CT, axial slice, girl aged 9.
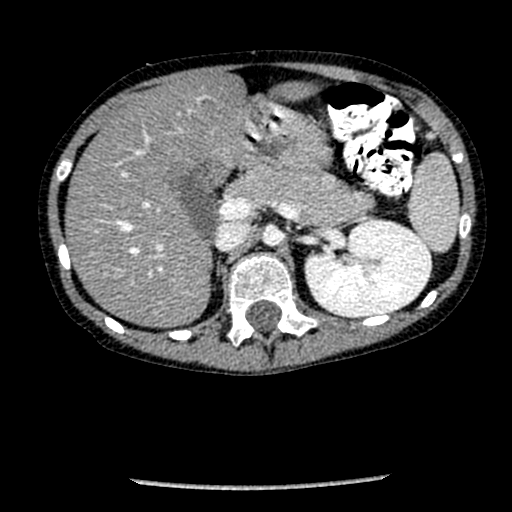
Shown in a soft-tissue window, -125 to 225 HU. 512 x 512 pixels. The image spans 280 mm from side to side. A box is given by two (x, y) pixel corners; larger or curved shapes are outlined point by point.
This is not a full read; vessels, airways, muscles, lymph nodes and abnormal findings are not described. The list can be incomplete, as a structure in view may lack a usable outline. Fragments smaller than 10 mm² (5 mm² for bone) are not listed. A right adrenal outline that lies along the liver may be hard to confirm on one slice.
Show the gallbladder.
Outline (181, 160) (192, 162) (200, 167) (213, 193) (218, 211) (218, 227) (216, 236) (210, 244) (205, 243) (193, 230) (168, 189) (168, 171) (176, 162).
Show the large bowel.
Outline (349, 80) (362, 82) (393, 96) (413, 120) (415, 147) (411, 184) (402, 195) (386, 196) (368, 189) (351, 175) (344, 163) (342, 146) (330, 125) (327, 96) (335, 84).
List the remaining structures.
- Liver: outline (216, 72) (240, 76) (249, 96) (262, 94) (271, 86) (287, 81) (314, 82) (323, 87) (295, 100) (260, 97) (252, 101) (244, 115) (231, 170) (216, 187) (202, 166) (192, 159) (179, 158) (169, 165) (165, 173) (169, 197) (211, 253) (209, 295) (199, 316) (187, 323) (171, 327) (134, 323) (97, 302) (74, 268) (65, 227) (70, 182) (90, 141) (128, 100) (180, 78)
- Right adrenal: (217, 256)-(220, 276)
- Pancreas: outline (262, 165) (329, 173) (353, 190) (370, 193) (375, 199) (375, 205) (368, 213) (354, 219) (332, 225) (315, 225) (299, 221) (300, 208) (287, 201) (278, 200) (261, 205) (242, 196) (224, 198) (223, 192) (233, 180) (249, 168)
- Stomach: outline (259, 99) (297, 112) (316, 123) (331, 148) (332, 157) (328, 166) (315, 171) (267, 163) (237, 166) (235, 159) (246, 117) (252, 104)
- Vertebral canal: outline (259, 301) (272, 302) (280, 310) (279, 320) (275, 325) (268, 329) (258, 329) (252, 326) (247, 319) (247, 312) (249, 307) (255, 302)
- Left kidney: outline (369, 220) (394, 222) (413, 232) (430, 254) (430, 273) (416, 297) (394, 311) (359, 317) (338, 315) (324, 308) (313, 296) (306, 280) (305, 261) (311, 254) (325, 253) (342, 264) (357, 264) (360, 260) (348, 249) (348, 237) (356, 225)
- Spleen: outline (432, 152) (440, 152) (448, 158) (458, 195) (456, 233) (449, 247) (442, 252) (433, 251) (424, 242) (413, 227) (408, 212) (415, 173) (423, 159)
- Bone: (57, 161)-(70, 179); (58, 245)-(69, 268); (105, 317)-(123, 333); (170, 330)-(190, 340); outline (261, 256) (276, 258) (285, 266) (291, 283) (291, 295) (295, 308) (303, 316) (313, 319) (316, 324) (300, 335) (283, 332) (277, 325) (282, 316) (281, 308) (274, 301) (263, 298) (246, 308) (244, 316) (253, 331) (249, 337) (242, 339) (236, 345) (228, 336) (233, 326) (230, 310) (232, 276) (242, 262); (363, 315)-(388, 325); (421, 291)-(436, 307); (460, 215)-(470, 237)
- Body surface (skin): outline (264, 49) (339, 52) (382, 62) (420, 81) (455, 113) (473, 142) (485, 186) (485, 246) (471, 286) (439, 324) (418, 337) (364, 355) (283, 373) (242, 376) (188, 371) (140, 361) (107, 349) (65, 312) (44, 263) (38, 231) (38, 194) (52, 150) (73, 121) (103, 90) (141, 66) (186, 56)